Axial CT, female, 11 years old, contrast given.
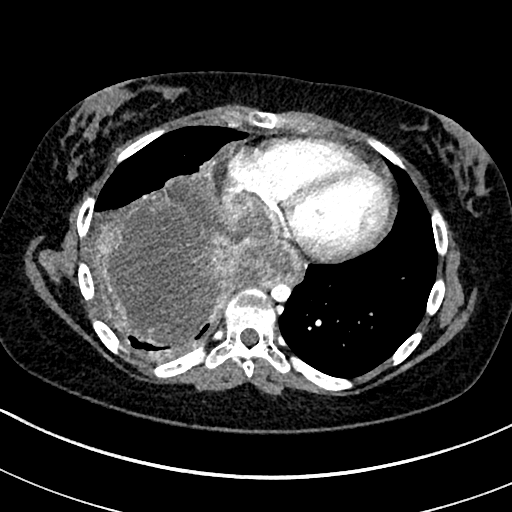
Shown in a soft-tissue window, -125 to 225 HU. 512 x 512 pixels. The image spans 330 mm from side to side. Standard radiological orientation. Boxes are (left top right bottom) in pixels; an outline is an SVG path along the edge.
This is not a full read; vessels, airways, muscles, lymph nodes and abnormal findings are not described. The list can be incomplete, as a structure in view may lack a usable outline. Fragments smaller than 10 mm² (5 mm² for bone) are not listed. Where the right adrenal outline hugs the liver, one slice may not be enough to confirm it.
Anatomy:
Right breast: outline M168 75L205 79L215 86V93L196 109L125 138L96 172L76 189L62 191L47 183L43 165L48 143L58 124L76 106L112 86Z. The right lung is at outline M192 126L229 128L244 135L221 145L196 170L173 175L157 189L143 193L124 205L96 209L103 187L125 160L161 136Z. Heart: outline M278 132H311L351 138L366 145L383 161L397 187L398 205L389 231L378 243L351 259L315 261L284 237L279 222L263 204L247 195L223 192L216 186L212 165L224 147L252 136Z. Spinal canal: (241 329 257 344). Left lung at outline M391 165L409 177L429 214L437 254L435 279L419 323L389 357L360 375L336 377L313 367L292 350L282 335L279 319L309 265H336L353 260L374 249L389 233L400 202L398 183Z. The esophagus is at (293 261 304 271). The left breast is at outline M421 113L438 114L460 126L499 172L504 192L501 212L488 236L476 245H468L458 238L431 182L400 150L380 136L394 120Z. The bones are at outline M89 198L93 200L91 218L87 231L84 235L81 236L78 232L77 217L80 208Z; outline M82 264H84L89 270L93 284V294L90 298L87 299L82 294L78 281V270Z; outline M96 321L105 324L117 338L118 346L116 352H113L109 349L101 340L94 329V323Z; outline M157 131L162 132L130 155L118 160L119 155L126 148L144 136Z; outline M200 347L203 352L202 359L185 371L168 377H161L156 374L155 369L158 366L177 359Z; outline M236 298L235 307L249 306L273 311L272 343L283 354L289 365L286 372L280 371L265 358L253 355L248 359L253 364V371L250 376L246 374L242 366L248 359L240 355L236 357L238 362L229 357L213 368L206 365V358L227 338L228 318L226 310L228 304Z with a hole M247 327L252 328L258 335L257 343L249 349L239 338V334Z; (212 332 221 341); (243 289 265 298); outline M259 112L273 114L277 119L274 126L269 128L251 123V115Z; (279 338 285 345); outline M293 358L300 360L323 374L345 380L350 384V386L338 390H330L321 387L308 379L294 366L292 359Z; outline M371 141L378 142L386 147L400 160L403 166L402 167L399 164L390 160L378 151L370 143Z; outline M417 333L421 335L417 345L403 360L395 364L393 356L398 348L408 338Z; outline M438 281H441L444 285V295L438 308L431 314L427 310L428 298L433 286Z; outline M436 213L440 216L444 223L447 233V247L443 253H441L437 249L434 238L432 217Z. Skin surface: outline M206 70L274 74L381 92L447 116L486 150L510 189L511 315L487 365L459 397L410 417L354 429L293 435L224 433L168 425L102 407L30 375L1 348V210L44 135L73 106L107 86L143 76Z.